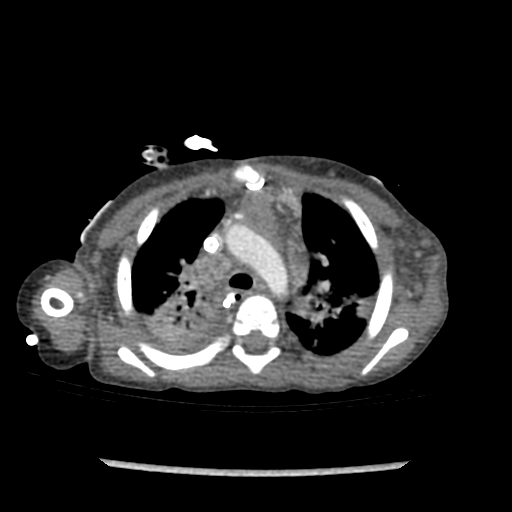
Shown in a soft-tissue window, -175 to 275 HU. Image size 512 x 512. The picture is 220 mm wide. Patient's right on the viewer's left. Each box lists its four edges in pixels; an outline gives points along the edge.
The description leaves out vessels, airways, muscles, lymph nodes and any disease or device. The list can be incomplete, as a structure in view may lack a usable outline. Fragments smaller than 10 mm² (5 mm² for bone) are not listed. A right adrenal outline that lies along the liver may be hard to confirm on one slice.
Transverse CT slice, boy, 2 years old, with intravenous and oral contrast.
Structures:
- Vertebral canal: left=245, top=331, right=267, bottom=351
- Right lung: outline (189, 200) (218, 200) (223, 207) (221, 216) (203, 238) (195, 256) (189, 261) (179, 256) (179, 270) (164, 273) (176, 280) (175, 287) (169, 291) (163, 289) (163, 299) (150, 309) (140, 309) (135, 305) (132, 293) (132, 270) (136, 257) (162, 219) (178, 205)
- Left lung: outline (348, 307) (353, 307) (353, 314) (358, 320) (363, 322) (363, 326) (361, 332) (351, 343) (333, 353) (316, 352) (313, 349) (318, 343) (316, 339) (313, 340) (309, 347) (306, 346) (290, 326) (287, 317) (288, 314) (293, 314) (299, 317) (305, 322) (309, 330) (315, 330) (317, 328) (323, 329) (327, 321) (340, 320) (343, 311); outline (306, 194) (328, 200) (353, 221) (375, 262) (377, 288) (373, 292) (367, 295) (357, 291) (347, 293) (335, 305) (330, 297) (336, 288) (327, 277) (318, 276) (310, 281) (312, 262) (316, 261) (327, 268) (330, 261) (324, 253) (310, 249) (304, 240) (302, 198)
- Thymus: outline (249, 190) (263, 191) (270, 197) (285, 245) (283, 250) (274, 245) (257, 230) (233, 216) (241, 206) (244, 197)
- Esophagus: left=222, top=290, right=242, bottom=308
- Bone: left=41, top=287, right=73, bottom=317; left=117, top=258, right=131, bottom=312; outline (121, 347) (127, 348) (154, 374) (151, 376) (139, 367) (125, 362) (118, 354) (118, 350); left=137, top=210, right=157, bottom=243; outline (220, 339) (222, 339) (221, 342) (224, 345) (209, 361) (201, 365) (196, 365) (177, 370) (168, 369) (156, 364) (145, 354) (141, 349) (140, 345) (144, 344) (155, 350) (170, 355) (188, 355) (199, 352); left=233, top=296, right=278, bottom=337; outline (236, 345) (240, 346) (244, 353) (247, 355) (264, 355) (273, 347) (277, 348) (279, 350) (279, 353) (266, 363) (258, 372) (254, 373) (245, 363) (234, 354) (233, 348); left=235, top=166, right=260, bottom=183; outline (346, 201) (351, 201) (356, 204) (369, 220) (376, 237) (375, 247) (373, 247) (365, 237) (352, 213) (346, 205); outline (398, 328) (404, 328) (407, 330) (407, 337) (403, 341) (391, 347) (368, 371) (363, 373) (362, 372) (365, 367) (376, 356) (392, 332); outline (388, 274) (391, 277) (392, 284) (390, 305) (385, 320) (380, 329) (375, 335) (371, 337) (369, 333) (370, 320) (376, 304) (382, 281) (384, 277)
- Body surface (skin): outline (272, 154) (325, 158) (368, 174) (439, 241) (447, 266) (447, 311) (435, 336) (404, 369) (375, 385) (343, 393) (315, 395) (289, 390) (269, 394) (240, 389) (200, 395) (175, 387) (160, 393) (122, 389) (97, 380) (85, 363) (58, 369) (39, 355) (36, 338) (18, 311) (22, 285) (43, 264) (53, 260) (73, 260) (88, 223) (107, 202) (138, 176) (165, 166)